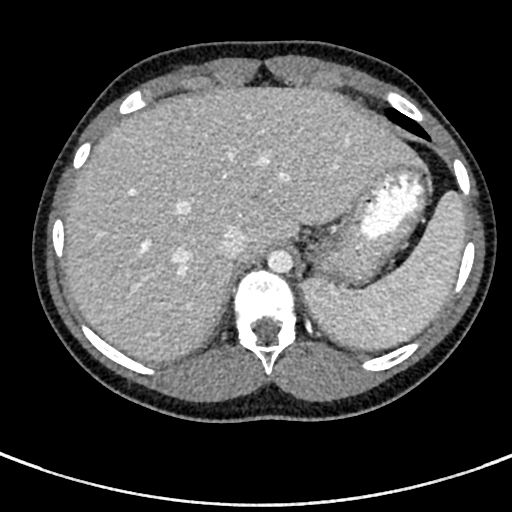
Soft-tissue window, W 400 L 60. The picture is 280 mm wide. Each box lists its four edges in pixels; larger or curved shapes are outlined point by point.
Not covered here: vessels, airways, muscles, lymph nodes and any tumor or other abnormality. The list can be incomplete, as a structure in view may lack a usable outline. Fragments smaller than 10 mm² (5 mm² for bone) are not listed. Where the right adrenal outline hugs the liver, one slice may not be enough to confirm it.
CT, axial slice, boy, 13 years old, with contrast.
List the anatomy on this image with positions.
Liver at outline (240, 87) (299, 87) (327, 92) (390, 130) (423, 160) (429, 172) (425, 174) (409, 163) (395, 163) (381, 169) (358, 190) (336, 218) (306, 226) (295, 236) (269, 245) (238, 267) (231, 276) (211, 334) (199, 349) (168, 362) (140, 361) (108, 343) (89, 325) (70, 289) (65, 270) (64, 226) (74, 183) (98, 141) (122, 120) (144, 109) (186, 96). Spinal canal at left=252, top=317, right=279, bottom=338. Spleen: outline (447, 190) (454, 190) (461, 200) (464, 243) (451, 291) (433, 320) (412, 338) (376, 351) (351, 350) (330, 340) (318, 327) (306, 305) (302, 281) (309, 276) (317, 276) (343, 287) (360, 289) (382, 279) (415, 249) (439, 199). The stomach is at outline (402, 165) (416, 169) (423, 176) (427, 204) (401, 246) (370, 280) (360, 285) (315, 271) (305, 255) (311, 239) (339, 220) (371, 180). Left lung at outline (388, 109) (392, 109) (413, 121) (423, 131) (425, 136) (417, 135) (405, 127) (399, 125) (395, 121) (393, 121) (387, 115). Bones at left=52, top=220, right=63, bottom=256; left=74, top=143, right=89, bottom=168; outline (83, 326) (88, 328) (100, 339) (126, 357) (152, 370) (153, 372) (137, 372) (109, 358) (93, 345) (86, 337) (82, 329); left=120, top=91, right=144, bottom=113; outline (261, 270) (276, 275) (285, 282) (292, 297) (291, 312) (295, 318) (294, 339) (276, 356) (269, 373) (266, 372) (261, 359) (240, 342) (237, 327) (239, 316) (235, 308) (236, 294) (242, 280) (248, 274) with a hole (263, 315) (272, 316) (282, 322) (282, 328) (278, 334) (279, 343) (276, 346) (266, 348) (255, 344) (256, 337) (250, 324); outline (410, 344) (416, 344) (417, 347) (405, 359) (391, 367) (381, 370) (369, 370) (363, 366) (364, 363) (369, 360) (381, 357); outline (390, 93) (397, 94) (406, 99) (418, 110) (422, 118) (420, 120) (414, 119) (394, 107) (388, 99); left=454, top=160, right=469, bottom=194; outline (469, 243) (471, 243) (474, 248) (473, 261) (466, 280) (461, 288) (458, 291) (456, 291) (456, 285) (460, 272) (463, 253) (466, 246). The skin surface is at outline (218, 40) (319, 40) (378, 58) (398, 68) (421, 88) (463, 139) (479, 166) (491, 198) (497, 234) (489, 288) (475, 320) (453, 352) (416, 387) (386, 405) (328, 421) (266, 419) (204, 423) (173, 417) (125, 399) (95, 379) (70, 354) (44, 312) (32, 267) (32, 234) (44, 186) (68, 137) (100, 93) (136, 62) (171, 48).